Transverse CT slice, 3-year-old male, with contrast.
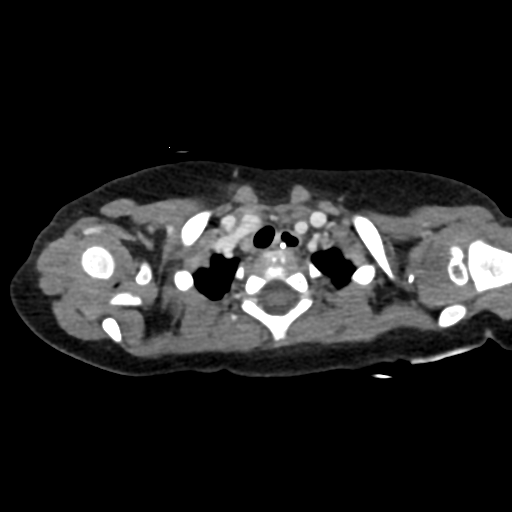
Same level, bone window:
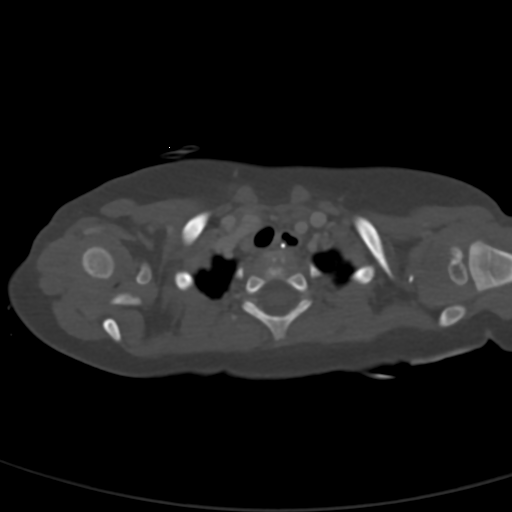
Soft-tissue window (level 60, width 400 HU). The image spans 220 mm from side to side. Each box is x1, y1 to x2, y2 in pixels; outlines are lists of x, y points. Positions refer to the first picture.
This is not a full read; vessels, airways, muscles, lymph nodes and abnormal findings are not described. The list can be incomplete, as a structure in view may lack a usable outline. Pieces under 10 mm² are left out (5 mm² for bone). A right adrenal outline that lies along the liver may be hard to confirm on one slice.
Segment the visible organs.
| Label | Position |
|---|---|
| Vertebral canal | x1=259 y1=280 x2=297 y2=314 |
| Right lung | x1=194 y1=256 x2=236 y2=298; area 2.1 cm² |
| Left lung | x1=310 y1=246 x2=355 y2=289; area 2.4 cm² |
| Esophagus | x1=274 y1=228 x2=301 y2=250 |
| Bone | x1=82 y1=246 x2=113 y2=278; x1=102 y1=318 x2=120 y2=341; x1=111 y1=293 x2=140 y2=304; x1=136 y1=265 x2=150 y2=284; x1=174 y1=271 x2=192 y2=290; outline [202, 212, 209, 213, 206, 224, 198, 237, 189, 245, 186, 245, 183, 242, 181, 236, 182, 228, 189, 219]; x1=237 y1=269 x2=241 y2=277; outline [303, 298, 307, 298, 310, 300, 310, 305, 288, 325, 283, 337, 278, 339, 275, 338, 271, 330, 264, 323, 245, 311, 242, 307, 245, 300, 251, 300, 261, 310, 271, 316, 284, 316, 293, 309]; x1=245 y1=267 x2=283 y2=294; x1=285 y1=273 x2=307 y2=292; x1=310 y1=267 x2=317 y2=275; x1=353 y1=265 x2=374 y2=284; outline [359, 216, 367, 219, 376, 229, 381, 240, 383, 252, 389, 266, 391, 276, 381, 267, 358, 233, 354, 220, 356, 217]; x1=439 y1=305 x2=465 y2=326; x1=448 y1=247 x2=467 y2=285; x1=468 y1=241 x2=511 y2=291 |
| Body surface (skin) | outline [182, 159, 221, 160, 262, 167, 401, 168, 438, 174, 479, 190, 511, 216, 510, 349, 485, 345, 424, 363, 389, 363, 279, 378, 218, 373, 131, 376, 90, 365, 43, 341, 17, 313, 10, 288, 17, 269, 44, 227, 65, 205, 111, 180] |